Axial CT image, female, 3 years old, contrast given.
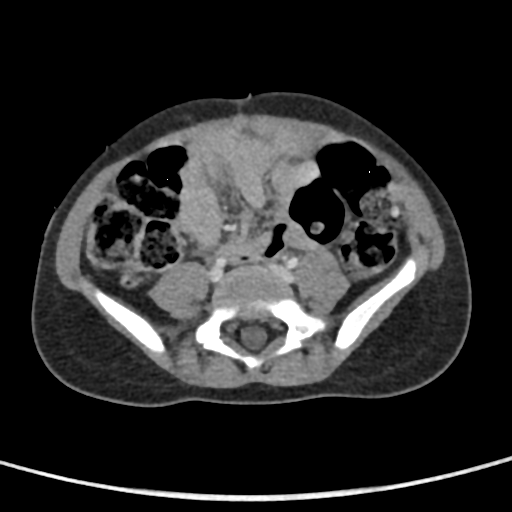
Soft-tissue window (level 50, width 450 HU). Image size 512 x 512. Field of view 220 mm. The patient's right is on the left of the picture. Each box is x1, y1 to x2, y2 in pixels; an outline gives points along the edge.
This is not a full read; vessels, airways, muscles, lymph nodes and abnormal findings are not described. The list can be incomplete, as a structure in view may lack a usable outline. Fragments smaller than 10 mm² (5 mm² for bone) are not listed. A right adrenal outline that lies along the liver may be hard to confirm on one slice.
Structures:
| Label | Position |
|---|---|
| Small intestine | outline [236, 120, 296, 124, 345, 137, 327, 140, 315, 147, 312, 161, 316, 174, 293, 188, 286, 204, 287, 218, 276, 221, 274, 213, 279, 201, 271, 183, 273, 165, 261, 179, 265, 200, 261, 207, 256, 208, 236, 187, 213, 178, 201, 163, 200, 169, 222, 214, 220, 244, 226, 242, 229, 234, 239, 233, 241, 211, 252, 213, 246, 234, 248, 239, 265, 232, 267, 235, 256, 249, 227, 256, 193, 255, 197, 241, 178, 229, 185, 201, 184, 171, 191, 157, 188, 143, 206, 130]; x1=287 y1=224 x2=318 y2=249; 22.7 cm² |
| Large intestine | outline [170, 143, 183, 144, 189, 151, 189, 159, 182, 172, 183, 203, 176, 224, 182, 254, 169, 269, 138, 270, 135, 274, 143, 279, 134, 287, 127, 288, 120, 283, 121, 267, 100, 269, 88, 259, 88, 212, 95, 198, 111, 189, 113, 178, 127, 161]; outline [279, 221, 288, 222, 290, 227, 285, 236, 286, 245, 275, 259, 267, 262, 250, 262, 233, 266, 230, 264, 228, 259, 231, 255, 245, 251, 256, 251, 262, 248, 266, 243, 270, 229, 276, 222]; outline [346, 139, 359, 141, 388, 166, 406, 209, 398, 229, 395, 259, 379, 273, 361, 279, 352, 279, 346, 274, 334, 243, 322, 246, 310, 240, 287, 213, 292, 192, 318, 175, 314, 162, 317, 148]; 41.6 cm² |
| Bones | outline [97, 292, 100, 292, 143, 319, 159, 337, 163, 346, 163, 350, 155, 351, 140, 341, 105, 309, 96, 296]; outline [223, 308, 233, 309, 235, 312, 231, 317, 224, 319, 220, 323, 219, 338, 226, 346, 240, 356, 252, 357, 260, 361, 258, 365, 250, 367, 239, 357, 233, 357, 213, 349, 208, 349, 197, 340, 196, 333, 199, 327, 208, 321, 217, 309]; outline [288, 299, 295, 302, 305, 314, 320, 320, 324, 325, 322, 328, 318, 329, 311, 335, 302, 339, 300, 341, 301, 345, 299, 347, 293, 348, 283, 353, 277, 353, 286, 342, 289, 327, 282, 319, 277, 317, 267, 307, 267, 305]; outline [409, 260, 412, 260, 415, 263, 414, 278, 408, 284, 393, 293, 377, 308, 361, 329, 357, 337, 347, 347, 338, 347, 336, 345, 338, 333, 347, 316, 395, 278] |
| Skin surface | outline [260, 92, 301, 92, 332, 100, 389, 134, 429, 174, 455, 217, 469, 267, 471, 314, 459, 352, 432, 381, 412, 391, 379, 399, 337, 396, 269, 405, 193, 401, 137, 407, 96, 399, 69, 387, 43, 361, 32, 327, 32, 299, 40, 250, 46, 228, 58, 205, 89, 164, 145, 118, 196, 98, 245, 96] |